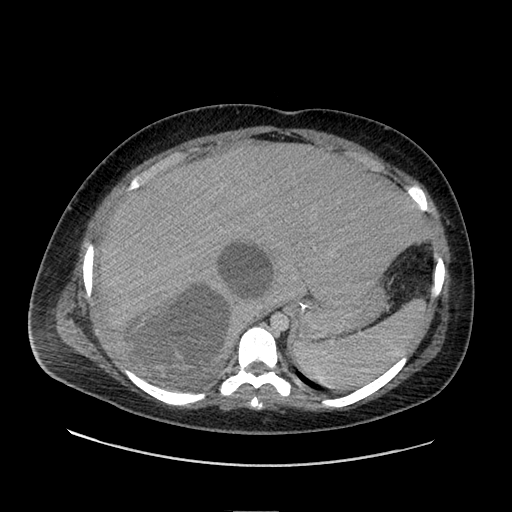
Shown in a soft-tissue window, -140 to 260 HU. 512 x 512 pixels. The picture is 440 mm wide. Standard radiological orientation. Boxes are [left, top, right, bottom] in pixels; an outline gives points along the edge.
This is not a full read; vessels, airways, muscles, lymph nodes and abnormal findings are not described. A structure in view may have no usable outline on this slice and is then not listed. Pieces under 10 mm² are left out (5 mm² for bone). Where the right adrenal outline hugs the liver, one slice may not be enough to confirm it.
CT, axial slice, 15-year-old male, with intravenous and oral contrast.
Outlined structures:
Spinal canal: [249, 361, 266, 374]
Esophagus: [289, 297, 314, 315]
Liver: outline 262,143 307,144 352,160 388,182 418,209 427,223 430,241 406,247 373,287 350,305 326,307 306,292 266,313 239,335 219,373 204,387 179,389 150,381 121,358 104,328 97,285 97,258 102,236 123,204 146,182 201,158
Spleen: outline 415,298 424,300 426,307 413,339 394,363 366,383 351,389 330,387 305,373 296,362 292,353 293,341 324,340 362,332 381,323
Stomach: outline 378,286 381,286 386,291 388,305 384,312 372,322 349,333 331,337 299,338 297,336 299,319 310,314 316,306 328,310 344,309 360,302
Bones: [83, 246, 93, 295]; outline 126,371 132,373 146,383 160,389 176,393 187,393 193,395 203,394 203,397 193,402 188,402 185,404 167,403 154,397 135,384; [130, 180, 138, 188]; outline 252,328 262,328 272,336 277,358 272,367 260,359 255,359 243,369 244,371 256,377 268,372 273,372 289,384 289,393 287,395 283,396 270,383 264,383 256,388 250,383 244,382 228,395 221,392 222,384 230,377 235,376 241,368 238,359 240,340 242,336; [251, 397, 261, 407]; outline 403,358 405,359 405,361 400,370 390,380 369,395 343,406 332,406 323,403 325,400 342,398 353,393 375,379 377,379; outline 413,187 416,187 421,190 425,196 427,205 426,209 421,209 418,203 408,192 409,189; [433, 259, 444, 294]
Skin surface: outline 216,104 257,104 292,110 324,108 356,114 404,134 435,162 461,211 471,249 475,288 473,320 465,355 454,376 436,395 389,417 343,429 293,435 231,435 188,429 135,415 74,389 41,368 28,338 30,296 48,242 73,195 109,153 140,129 178,112